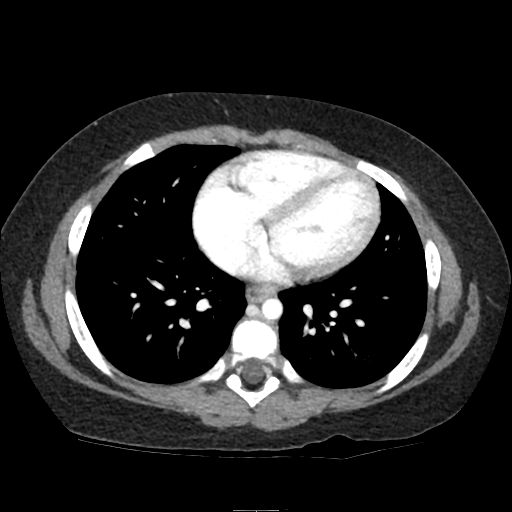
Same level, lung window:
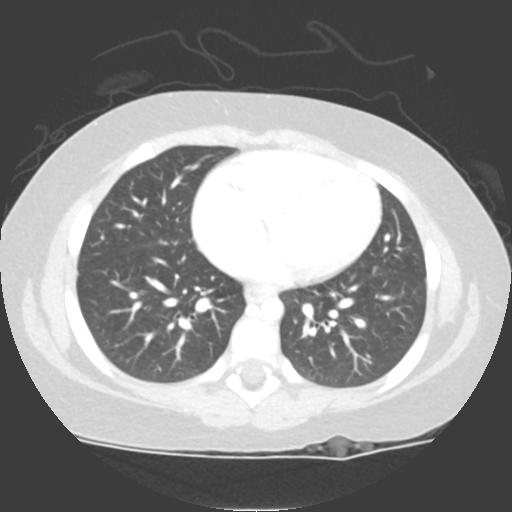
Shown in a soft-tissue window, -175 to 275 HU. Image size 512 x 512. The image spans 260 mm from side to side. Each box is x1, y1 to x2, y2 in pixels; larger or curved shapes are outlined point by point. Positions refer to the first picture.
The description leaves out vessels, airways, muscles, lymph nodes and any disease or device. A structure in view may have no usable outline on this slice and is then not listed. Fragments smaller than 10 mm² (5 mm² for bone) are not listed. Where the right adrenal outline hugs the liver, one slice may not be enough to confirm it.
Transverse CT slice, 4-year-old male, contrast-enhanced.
Anatomy:
| Label | Position |
|---|---|
| Right lung | outline [174, 146, 229, 146, 236, 150, 203, 178, 193, 198, 189, 221, 191, 238, 197, 249, 218, 270, 243, 285, 245, 307, 231, 328, 227, 346, 209, 368, 182, 381, 160, 383, 129, 375, 102, 352, 82, 314, 76, 279, 78, 257, 88, 225, 104, 197, 125, 172] with a hole [146, 276, 161, 282, 166, 290, 156, 289] with a hole [197, 285, 202, 291, 211, 290, 205, 296, 213, 305, 210, 310, 195, 310, 195, 303, 202, 296, 194, 289] with a hole [168, 297, 175, 297, 178, 302, 174, 306, 165, 306, 163, 301] with a hole [136, 301, 142, 304, 130, 320, 130, 308] with a hole [180, 315, 190, 319, 190, 330, 177, 325] with a hole [183, 333, 186, 338, 178, 360, 175, 345] |
| Heart | outline [261, 150, 318, 155, 354, 168, 371, 180, 378, 197, 378, 219, 370, 238, 353, 258, 325, 275, 289, 285, 245, 280, 222, 270, 209, 259, 193, 228, 194, 207, 200, 189, 208, 176, 225, 162, 241, 154] |
| Spinal canal | x1=243 y1=361 x2=263 y2=382 |
| Esophagus | x1=245 y1=286 x2=273 y2=302 |
| Left lung | outline [380, 186, 402, 204, 421, 244, 425, 263, 423, 322, 404, 355, 380, 377, 352, 387, 321, 385, 302, 376, 280, 348, 284, 304, 279, 294, 335, 276, 366, 249, 382, 221] with a hole [343, 297, 350, 297, 354, 302, 348, 308, 338, 308, 337, 302] with a hole [303, 303, 310, 303, 314, 308, 314, 320, 310, 324, 318, 329, 314, 336, 305, 338, 301, 336, 305, 321, 301, 311] with a hole [330, 309, 338, 310, 337, 323, 325, 332, 319, 323, 327, 322] with a hole [355, 317, 363, 319, 366, 326, 359, 328, 353, 322] with a hole [342, 330, 350, 337, 350, 345, 358, 355, 355, 362, 343, 341] |
| Bones | outline [68, 293, 71, 294, 74, 298, 93, 342, 107, 366, 108, 370, 106, 372, 99, 368, 88, 357, 74, 335, 66, 311, 66, 295]; outline [86, 206, 89, 207, 91, 211, 89, 220, 79, 248, 74, 253, 71, 251, 68, 245, 68, 236, 76, 216]; x1=126 y1=144 x2=152 y2=164; x1=204 y1=361 x2=224 y2=379; outline [232, 375, 237, 376, 240, 381, 241, 388, 247, 392, 260, 391, 270, 377, 276, 378, 278, 384, 274, 390, 254, 405, 251, 405, 227, 384, 228, 378]; outline [248, 320, 262, 322, 274, 332, 275, 348, 270, 354, 269, 358, 263, 359, 251, 356, 235, 362, 233, 361, 235, 352, 232, 344, 234, 333, 240, 324]; x1=283 y1=362 x2=298 y2=381; outline [360, 162, 364, 162, 375, 166, 391, 176, 400, 186, 403, 191, 404, 197, 399, 197, 374, 178, 360, 170, 358, 168, 358, 164]; outline [423, 336, 426, 337, 426, 343, 423, 352, 416, 364, 400, 381, 390, 387, 385, 387, 388, 381, 389, 374, 404, 358, 415, 343]; outline [428, 242, 432, 242, 436, 247, 441, 263, 439, 280, 437, 284, 433, 287, 430, 285, 428, 281, 426, 269, 426, 245] |
| Skin surface | outline [176, 92, 281, 95, 357, 110, 413, 135, 458, 174, 492, 223, 510, 257, 511, 270, 510, 300, 491, 353, 469, 395, 452, 416, 419, 435, 405, 439, 358, 441, 333, 438, 284, 451, 201, 451, 120, 445, 84, 437, 59, 418, 22, 358, 1, 300, 1, 223, 44, 163, 81, 129, 128, 103] |